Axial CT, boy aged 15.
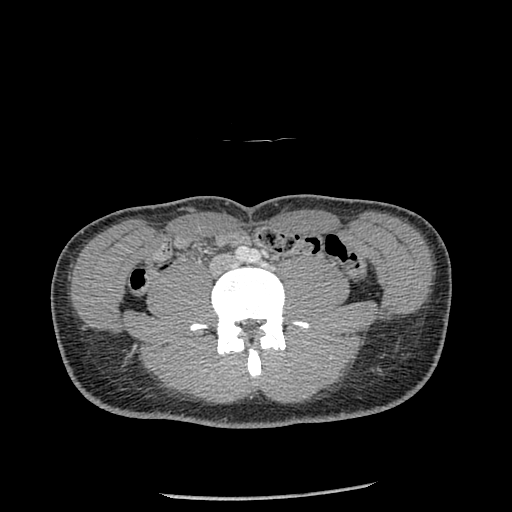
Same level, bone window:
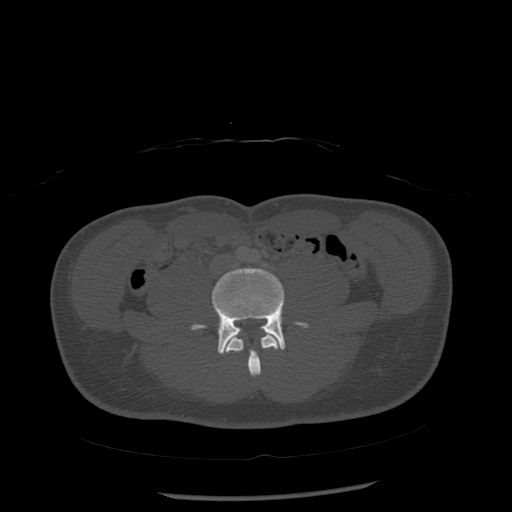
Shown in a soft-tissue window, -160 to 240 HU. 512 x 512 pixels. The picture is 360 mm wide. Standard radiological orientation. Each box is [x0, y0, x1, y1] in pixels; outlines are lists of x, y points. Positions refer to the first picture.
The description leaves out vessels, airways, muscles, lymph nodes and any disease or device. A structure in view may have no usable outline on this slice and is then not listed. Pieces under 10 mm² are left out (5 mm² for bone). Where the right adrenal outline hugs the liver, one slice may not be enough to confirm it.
Outlined structures:
- Small intestine: outline 235,229 242,230 250,240 251,245 232,247 203,245 191,247 185,249 181,253 183,259 182,262 173,268 158,274 154,273 143,263 145,258 170,239 212,236; about 9.1 cm² on this slice
- Large intestine: outline 136,266 143,266 151,273 148,288 146,292 139,297 134,296 128,287 128,276 131,270; outline 262,225 284,232 333,232 342,237 362,256 367,266 367,273 363,279 353,281 347,276 340,264 327,255 307,256 296,254 286,258 277,257 255,245 252,240 253,230; about 17.5 cm² on this slice
- Skeleton: [191, 324, 203, 329]; outline 238,268 261,268 274,275 281,283 284,294 281,330 285,342 282,349 262,347 260,339 264,331 261,327 265,321 249,317 235,323 240,329 238,336 243,341 243,348 240,351 218,352 219,318 212,304 212,291 224,274; outline 251,350 254,350 257,353 260,360 261,371 257,375 252,375 248,371 247,362; [297, 322, 307, 327]
- Outer skin contour: outline 292,194 393,204 422,217 440,236 451,268 449,316 437,364 417,392 393,407 360,417 238,429 119,415 97,406 79,391 62,361 50,306 56,263 65,245 79,230 118,210 194,196 217,196 253,205